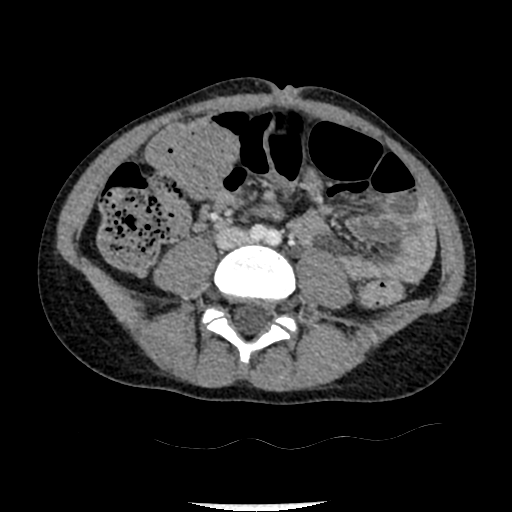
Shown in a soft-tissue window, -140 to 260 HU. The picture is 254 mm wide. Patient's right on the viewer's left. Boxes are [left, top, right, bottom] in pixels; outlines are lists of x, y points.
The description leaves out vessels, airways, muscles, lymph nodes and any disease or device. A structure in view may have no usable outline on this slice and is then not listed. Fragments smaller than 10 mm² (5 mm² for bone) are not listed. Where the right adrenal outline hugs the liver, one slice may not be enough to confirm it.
Pediatric CT, axial slice, 8-year-old female, with intravenous contrast.
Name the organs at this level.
Small bowel and large bowel.
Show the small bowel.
Outline 280,107 300,111 305,116 307,125 305,132 299,136 275,131 269,131 264,135 263,143 267,162 274,180 253,175 243,186 243,202 239,207 228,206 221,212 213,210 212,198 223,179 240,160 240,134 255,114; outline 388,150 395,152 415,177 434,227 435,257 417,286 390,276 357,280 346,271 338,254 304,246 285,225 311,205 302,178 308,164 325,181 361,182 370,178; area 40.1 cm².
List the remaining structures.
Large bowel: outline 226,110 243,110 250,116 237,137 238,158 209,199 189,203 192,220 187,236 177,243 163,244 154,267 144,277 131,275 104,262 95,242 100,221 97,199 113,169 124,160 139,156 149,139 167,124; outline 263,200 274,200 278,202 285,211 284,218 278,221 273,221 251,216 248,218 246,223 240,220 242,214 250,206 256,202; outline 321,118 379,139 384,144 384,152 369,177 353,181 326,179 306,159 295,191 285,195 270,166 266,136 283,134 300,138 308,132 315,120; outline 377,278 391,278 400,282 406,290 406,295 401,301 394,304 367,311 362,310 358,306 356,301 358,284 364,280; area 54.5 cm²
Bone: outline 208,309 214,309 222,312 222,316 226,319 227,324 246,344 252,344 256,342 262,335 270,330 273,324 285,331 289,335 289,337 286,339 274,341 263,347 252,350 249,354 248,360 244,362 240,359 240,352 234,344 222,335 208,329 207,326 209,322 203,321 204,314; outline 249,246 271,249 288,263 293,273 295,287 285,297 278,299 243,297 226,293 217,286 214,276 221,261 234,250; [276, 317, 295, 330]
Body surface (skin): outline 243,77 285,86 322,87 357,101 422,154 455,196 467,221 475,253 473,309 456,357 434,382 420,391 399,399 375,402 268,404 199,399 127,385 105,377 75,357 52,329 39,294 38,252 48,213 73,170 102,141 140,116 211,84